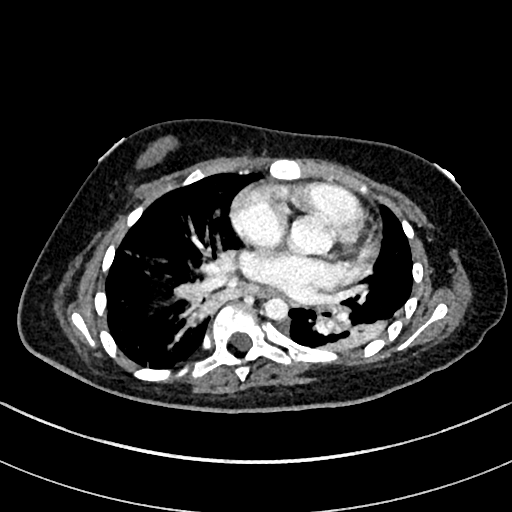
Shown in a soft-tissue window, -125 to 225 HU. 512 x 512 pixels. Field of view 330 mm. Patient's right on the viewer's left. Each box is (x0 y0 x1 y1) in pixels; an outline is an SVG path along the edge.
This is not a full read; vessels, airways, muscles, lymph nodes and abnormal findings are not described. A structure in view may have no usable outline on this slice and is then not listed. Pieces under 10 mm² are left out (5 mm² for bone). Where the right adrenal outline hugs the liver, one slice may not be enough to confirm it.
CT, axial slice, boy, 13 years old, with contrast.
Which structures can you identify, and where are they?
| Label | Position |
|---|---|
| Right lung | outline M217 174L256 176L233 196L227 209L226 216L237 240L234 247L225 246L224 236L212 225L222 215V209L216 207L206 218L202 238L196 232L190 215L182 218L187 226L183 235L190 243L192 254L184 257L173 270L167 269L171 262L164 255L124 250L129 256L143 261L144 319L153 324L162 321L168 328H175L165 345L166 352H171L188 331L194 332L203 327L201 341L188 355L175 359L168 367H151L148 362L144 365L127 355L126 348L121 346L108 323L106 280L116 252L130 229L157 200Z |
| Heart | outline M280 179L335 182L361 193L374 204L380 217V242L370 269L361 279L333 291L306 292L282 287L260 272L232 224L230 208L238 194L248 186Z |
| Spinal canal | (232 333 251 350) |
| Esophagus | (256 288 277 297) |
| Left lung | outline M295 308L311 310L315 314L313 327L319 333L325 336L332 334L335 336V338L332 341H328L321 345L313 347L303 345L293 340L290 335L291 318L289 312Z; outline M384 207L398 219L409 244L412 261L411 291L404 303L390 317L370 323H354L350 316L351 309L345 302L356 297L357 301L362 303L366 298L368 284L364 280L373 273L380 250L383 236L381 210Z |
| Bones | outline M74 313L78 314L83 320L87 331L94 343L93 345L88 341L82 331L73 322L72 314Z; (94 293 105 315); (100 331 115 356); (102 246 114 270); (127 208 142 225); (135 368 169 380); (184 170 203 184); outline M228 306L234 310H240L245 315H249L254 324L262 332L263 340L270 346L283 352L290 359V362H278L265 355H259L254 359H246V355L253 345L252 339L246 332L236 330L228 337L225 348L239 362L230 365L221 363L195 377L193 372L196 364L211 357L216 350L214 324L221 310Z; (204 336 209 347); (236 368 248 380); outline M268 323L293 342L311 349H321L330 351L336 357L328 361H304L300 359H295L290 355V351L287 347L269 339L266 331L262 328V326Z; (270 160 300 178); (364 340 384 356); (388 321 401 340); outline M441 303L444 304L447 308L445 315L439 319L430 322L405 347L398 349L429 320L434 310Z; (402 221 413 237); (405 298 416 317); (412 263 423 282) |
| Skin surface | outline M187 118H210L289 132L384 142L440 166L453 177L473 205L501 256L510 295L500 318L471 351L448 367L379 399L346 407L237 414L173 409L106 393L44 363L23 344L17 315L26 281L56 224L95 165L117 142L152 124Z |